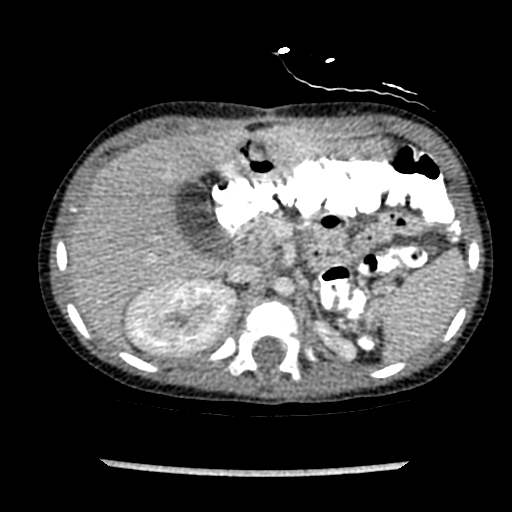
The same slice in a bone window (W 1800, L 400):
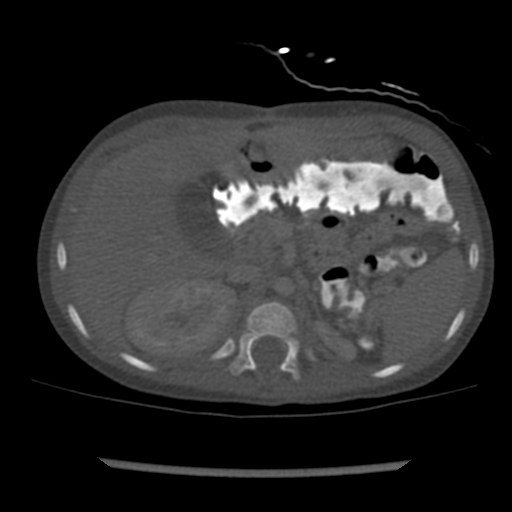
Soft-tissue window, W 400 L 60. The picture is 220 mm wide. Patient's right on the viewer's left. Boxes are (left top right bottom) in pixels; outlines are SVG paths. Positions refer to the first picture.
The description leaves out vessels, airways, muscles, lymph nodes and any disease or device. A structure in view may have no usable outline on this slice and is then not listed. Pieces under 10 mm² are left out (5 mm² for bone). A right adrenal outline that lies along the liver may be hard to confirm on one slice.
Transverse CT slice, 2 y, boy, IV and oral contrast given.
On this slice:
Liver at outline M228 132H242L244 137L222 159L177 185L171 211L172 223L183 242L199 256L225 266L224 269L206 276L162 279L136 291L125 302L120 314L122 334L131 352L114 347L86 321L71 277L72 242L94 179L110 162L134 148L187 136Z; area 33.6 cm². Right kidney: outline M183 279L216 281L233 291L235 302L227 325L209 345L187 355L166 356L142 348L128 336L124 327L129 305L151 288Z; area 12.3 cm². Gallbladder at outline M187 182L204 184L216 221L230 235V257L228 261L218 262L202 255L192 248L183 237L176 222L175 205L180 186Z; area 5.4 cm². Large bowel at outline M399 143L416 146L437 160L458 217L460 241L443 247L419 267H399L359 283L368 297L361 320L376 341L374 350L365 351L335 319V314L319 303L318 272L329 264L356 266L364 254L384 246L436 242L446 235L447 226L427 221L402 207H388L362 215L345 216L321 211L295 219L263 209L230 228L219 223L210 186L200 176L207 172H221L255 182L287 181L304 161L347 158L384 162Z; area 32.6 cm². Small bowel at outline M272 127L318 131L378 130L388 136L390 148L382 159L333 154L303 157L286 178H260L214 169L235 153L248 135Z; outline M385 211L413 214L425 224L443 226L444 232L441 235L409 236L372 245L358 254L356 263L329 259L312 273L304 267L295 238L296 222L311 219L318 214L354 219Z; area 19.2 cm². Duodenum: outline M258 215L264 216L273 234L274 245L271 253L267 257L258 261H244L239 259L234 254L232 245L233 237L241 225Z; area 2.8 cm². The vertebral canal is at outline M263 337L276 338L281 340L285 344L286 350L284 357L280 363L273 368H264L260 366L256 362L252 353L253 344Z. Pancreas at (268 216 293 240); outline M394 273H403L405 274V276L389 300L381 316L377 330L373 331L368 327L365 321L366 311L373 294V285L377 280Z; area 2.8 cm². The left kidney is at outline M317 320L328 325L349 340L355 346L356 351L351 360H346L319 336L314 327V323Z; area 1.5 cm². Spleen at outline M453 249L458 251L463 262V281L450 317L438 334L419 351L401 361L386 363L384 348L387 310L410 278Z; area 10.0 cm². The bone is at (56 242 66 270); (67 304 89 337); (120 352 156 371); (210 337 235 360); outline M272 301L286 306L295 320L296 332H292L290 335L299 342L296 355L299 378L294 379L290 372L282 371L279 368L286 356L287 347L278 337L272 335L261 336L253 343L251 355L256 368L254 370L245 369L238 374H233L229 366L239 353V339L247 328L246 319L248 315L256 306Z; (372 363 404 377); (444 309 465 340); (468 242 479 269). Body surface (skin) at outline M347 98L398 104L436 125L465 161L485 207L493 254L489 298L473 334L439 375L401 393L329 404L264 406L193 401L154 395L123 385L91 366L65 342L48 315L40 290V234L46 212L62 179L104 128L135 110L170 101L205 100L275 106Z.